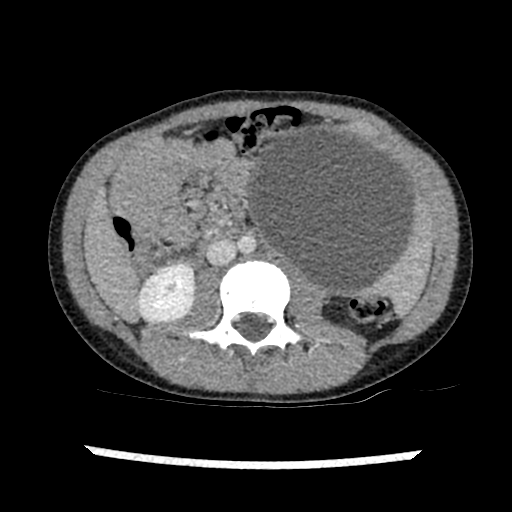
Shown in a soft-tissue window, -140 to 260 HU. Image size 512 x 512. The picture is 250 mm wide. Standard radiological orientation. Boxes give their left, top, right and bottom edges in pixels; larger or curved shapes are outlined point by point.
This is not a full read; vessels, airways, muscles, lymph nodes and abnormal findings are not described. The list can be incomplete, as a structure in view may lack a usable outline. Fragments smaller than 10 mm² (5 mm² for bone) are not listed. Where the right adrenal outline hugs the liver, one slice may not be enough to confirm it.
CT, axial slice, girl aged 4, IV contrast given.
Outlined structures:
- Liver: outline (101, 186) (105, 189) (113, 232) (131, 259) (136, 273) (138, 320) (134, 324) (120, 318) (104, 303) (90, 279) (86, 266) (84, 225) (90, 205)
- Small intestine: outline (209, 129) (224, 134) (235, 147) (237, 155) (256, 160) (247, 183) (245, 203) (230, 204) (201, 197) (218, 223) (199, 233) (192, 242) (157, 249) (146, 259) (146, 247) (134, 222) (121, 213) (110, 212) (107, 193) (110, 178) (132, 149) (154, 136) (173, 134) (189, 138)
- Large intestine: outline (115, 214) (124, 216) (132, 222) (143, 244) (144, 260) (150, 272) (149, 275) (143, 281) (140, 281) (134, 260) (114, 230) (112, 224) (112, 217); outline (280, 104) (290, 104) (300, 108) (305, 115) (304, 122) (301, 125) (287, 129) (275, 137) (256, 157) (248, 157) (240, 153) (220, 119) (224, 116); outline (353, 297) (377, 297) (386, 300) (391, 306) (393, 312) (392, 319) (386, 325) (376, 329) (366, 327) (353, 317) (347, 310) (346, 300) (348, 298)
- Right kidney: outline (175, 264) (186, 264) (193, 273) (194, 289) (189, 312) (182, 319) (171, 323) (156, 324) (146, 321) (138, 310) (138, 298) (143, 284) (156, 272)
- Duodenum: outline (237, 204) (242, 205) (245, 213) (243, 219) (243, 233) (237, 237) (219, 238) (211, 242) (206, 247) (203, 262) (199, 266) (195, 267) (186, 261) (171, 263) (159, 268) (155, 268) (152, 265) (151, 258) (156, 252) (189, 246) (208, 230) (229, 224) (233, 220) (230, 208)
- Spleen: outline (355, 121) (373, 125) (409, 161) (427, 194) (433, 232) (431, 264) (419, 299) (404, 316) (396, 313) (388, 297) (338, 294) (311, 286) (266, 245) (248, 208) (248, 189) (254, 170) (264, 152) (280, 136) (300, 127)
- Bones: outline (247, 261) (272, 264) (286, 277) (289, 299) (284, 306) (282, 318) (284, 324) (299, 336) (294, 343) (288, 341) (283, 348) (273, 344) (260, 346) (253, 354) (243, 344) (231, 343) (222, 348) (217, 342) (211, 343) (203, 338) (190, 336) (191, 332) (213, 330) (220, 323) (224, 315) (220, 297) (222, 279) (231, 268) with a hole (241, 311) (271, 315) (276, 325) (259, 342) (249, 342) (230, 324) (232, 317)
- Skin surface: outline (223, 90) (314, 91) (367, 100) (411, 128) (451, 168) (463, 193) (471, 226) (472, 267) (467, 295) (443, 337) (395, 375) (357, 393) (312, 403) (273, 404) (183, 397) (152, 388) (113, 367) (83, 340) (67, 318) (52, 285) (48, 233) (54, 204) (72, 167) (90, 146) (113, 130) (177, 102)